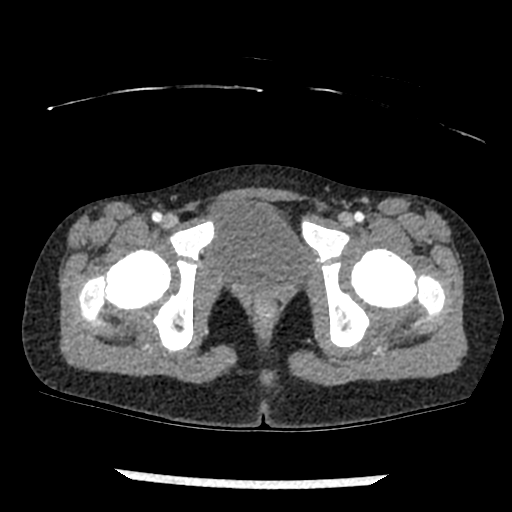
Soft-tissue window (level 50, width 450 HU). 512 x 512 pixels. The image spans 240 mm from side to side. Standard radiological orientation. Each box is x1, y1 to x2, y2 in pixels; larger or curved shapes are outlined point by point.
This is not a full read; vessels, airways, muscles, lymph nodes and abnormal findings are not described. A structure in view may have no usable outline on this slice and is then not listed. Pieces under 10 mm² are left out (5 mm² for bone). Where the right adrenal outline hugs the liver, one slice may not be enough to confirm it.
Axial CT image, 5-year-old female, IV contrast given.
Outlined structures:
| Organ or tissue | Where |
|---|---|
| Small intestine | x1=275 y1=209 x2=289 y2=222 |
| Urinary bladder | outline [233, 200, 270, 204, 273, 215, 294, 232, 308, 260, 306, 274, 300, 282, 282, 291, 255, 295, 229, 286, 218, 278, 207, 258, 215, 233, 207, 209, 211, 203]; 16.4 cm² |
| Rectum | x1=255 y1=310 x2=274 y2=337 |
| Uterus and cervix | x1=254 y1=296 x2=277 y2=309 |
| Right proximal femur | outline [139, 250, 153, 252, 166, 264, 169, 269, 167, 289, 158, 298, 140, 307, 121, 307, 113, 303, 104, 292, 103, 303, 96, 317, 92, 320, 86, 319, 82, 313, 80, 300, 87, 282, 98, 276, 105, 281, 108, 271, 115, 264]; 8.1 cm² |
| Left proximal femur | outline [372, 250, 387, 250, 395, 254, 413, 271, 413, 284, 416, 291, 405, 303, 394, 307, 373, 305, 360, 297, 354, 289, 352, 269, 365, 254]; outline [421, 275, 425, 275, 434, 279, 440, 285, 443, 292, 444, 297, 442, 306, 435, 313, 430, 314, 427, 308, 418, 299, 418, 279]; 8.1 cm² |
| Other bones | outline [178, 260, 197, 266, 194, 275, 192, 300, 193, 333, 191, 340, 185, 347, 178, 350, 170, 350, 162, 344, 153, 319, 164, 303, 179, 291, 181, 277, 176, 263]; outline [207, 221, 210, 221, 213, 225, 213, 237, 209, 243, 198, 252, 197, 259, 195, 260, 187, 256, 179, 255, 172, 245, 170, 238, 175, 233, 181, 230, 186, 230]; outline [305, 221, 344, 233, 348, 237, 348, 240, 344, 245, 341, 253, 338, 256, 331, 257, 323, 262, 317, 260, 320, 257, 319, 254, 305, 240, 302, 233, 302, 224]; outline [337, 262, 340, 264, 338, 271, 338, 285, 340, 290, 347, 294, 364, 311, 369, 320, 361, 339, 349, 347, 341, 347, 333, 343, 329, 333, 329, 310, 322, 266] |
| Skin surface | outline [250, 164, 288, 166, 351, 186, 423, 196, 446, 205, 467, 223, 489, 262, 500, 301, 501, 320, 487, 362, 463, 399, 447, 407, 355, 427, 319, 431, 265, 428, 226, 431, 181, 426, 68, 395, 51, 388, 36, 375, 26, 356, 22, 338, 24, 302, 30, 276, 44, 244, 68, 215, 104, 198, 154, 190, 213, 170] |